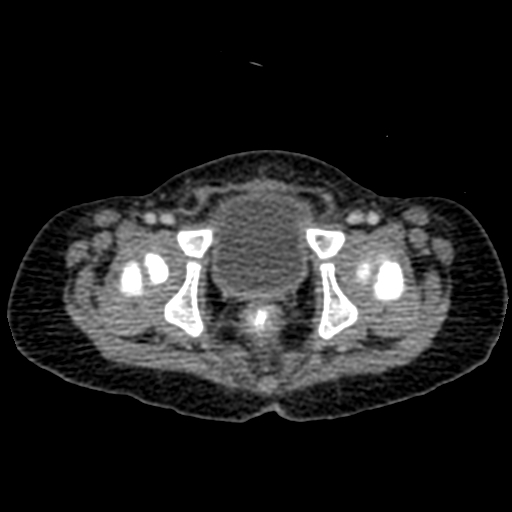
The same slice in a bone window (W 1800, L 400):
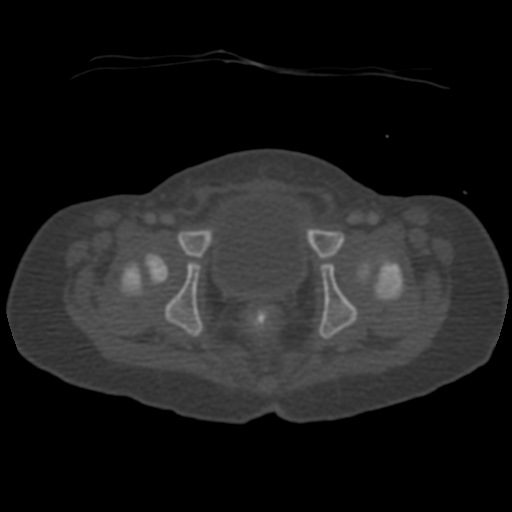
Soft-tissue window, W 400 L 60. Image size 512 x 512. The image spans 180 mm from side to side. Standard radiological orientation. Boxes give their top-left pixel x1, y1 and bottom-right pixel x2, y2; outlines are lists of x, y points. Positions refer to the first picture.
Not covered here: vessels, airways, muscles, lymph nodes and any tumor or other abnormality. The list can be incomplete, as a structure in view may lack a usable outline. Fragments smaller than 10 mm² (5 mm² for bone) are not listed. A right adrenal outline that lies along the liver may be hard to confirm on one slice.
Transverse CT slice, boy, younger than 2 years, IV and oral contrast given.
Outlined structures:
- Urinary bladder: outline [258, 191, 285, 194, 302, 201, 309, 208, 310, 216, 305, 226, 307, 274, 296, 288, 282, 297, 236, 298, 225, 293, 212, 275, 215, 245, 213, 213, 221, 202, 232, 196]
- Rectum: x1=238 y1=300 x2=284 y2=353
- Right proximal femur: x1=116 y1=251 x2=169 y2=299
- Left proximal femur: x1=351 y1=251 x2=404 y2=301
- Other bones: outline [188, 262, 195, 262, 200, 266, 196, 287, 196, 304, 203, 327, 200, 333, 196, 336, 189, 334, 180, 326, 168, 321, 164, 315, 166, 304, 179, 291, 186, 280, 186, 266]; x1=177 y1=229 x2=211 y2=257; x1=306 y1=228 x2=344 y2=258; outline [323, 263, 333, 264, 333, 274, 337, 286, 357, 310, 357, 317, 354, 322, 329, 338, 322, 337, 318, 332, 322, 312, 324, 310, 323, 279, 320, 269, 320, 266]
- Skin surface: outline [257, 149, 306, 154, 378, 192, 435, 196, 456, 202, 468, 210, 488, 234, 511, 278, 510, 309, 487, 356, 469, 372, 431, 391, 344, 417, 316, 421, 280, 417, 219, 421, 76, 385, 42, 369, 23, 353, 10, 325, 7, 301, 26, 249, 48, 220, 76, 204, 143, 192, 198, 164]